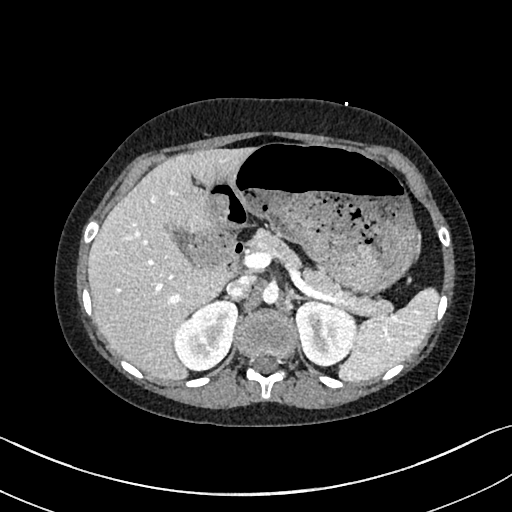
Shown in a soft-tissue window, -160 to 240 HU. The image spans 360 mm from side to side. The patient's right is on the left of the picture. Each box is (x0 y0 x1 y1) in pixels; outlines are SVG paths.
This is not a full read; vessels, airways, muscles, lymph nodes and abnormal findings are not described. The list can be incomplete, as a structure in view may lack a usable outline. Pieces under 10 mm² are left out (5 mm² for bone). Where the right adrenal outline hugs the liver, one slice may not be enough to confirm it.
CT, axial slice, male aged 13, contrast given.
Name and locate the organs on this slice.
Spinal canal: outline M262 355H271L275 358L277 366L271 372L267 373L256 369L254 361Z. The liver is at outline M250 147L252 149L230 179L216 182L207 189L205 211L222 227L186 229L173 223L163 225L194 267L232 275L215 297L192 311L175 328L172 349L186 376L168 379L146 373L123 357L98 327L88 275L92 244L118 202L167 159L188 151Z; about 99.3 cm² on this slice. Spleen at outline M428 288L437 291L438 303L433 320L419 345L403 360L373 378L359 381L341 379L339 369L350 357L360 325L370 318L397 312L419 292Z; about 23.2 cm² on this slice. The stomach is at outline M265 143L348 148L387 167L401 180L415 215L417 243L410 265L396 282L376 292L353 290L334 279L300 244L282 237L266 218L257 213L247 211V224L242 229L227 227L209 215L207 197L210 188L229 182L247 156Z; about 99.8 cm² on this slice. Pancreas: outline M259 227L267 229L288 245L308 268L325 274L351 292L387 301L393 309L389 313L374 316L350 311L329 293L312 286L279 251L273 248H252L248 244V239Z; about 12.5 cm² on this slice. The duodenum is at outline M200 228L227 230L242 240L244 249L234 273L200 267L192 261L183 246V241L191 231Z; about 10.6 cm² on this slice. The right kidney is at outline M216 301L231 302L237 309L229 349L223 358L213 366L203 370L191 369L181 362L174 349L176 331L195 312Z; about 15.9 cm² on this slice. Left kidney at outline M306 302H320L334 306L348 313L354 321L356 333L353 345L346 355L332 365L326 366L315 363L304 352L296 322V313Z; about 14.8 cm² on this slice. The skeleton is at (82 290 91 313); (84 222 97 241); (122 362 141 377); (186 377 208 387); outline M249 369H252L265 378L275 373L283 374L280 380L275 381L272 384L269 396L263 397L262 387L260 383L256 380H251L248 378L247 372Z; (320 376 342 388); (384 365 402 379); (437 296 446 318); (438 228 449 245). The outer skin contour is at outline M214 98H308L361 108L400 128L433 163L465 216L475 257L473 295L465 329L450 360L434 378L383 407L354 417L307 425L229 427L181 421L146 411L113 393L78 360L62 331L54 297L58 244L72 208L106 161L140 126L173 108Z.